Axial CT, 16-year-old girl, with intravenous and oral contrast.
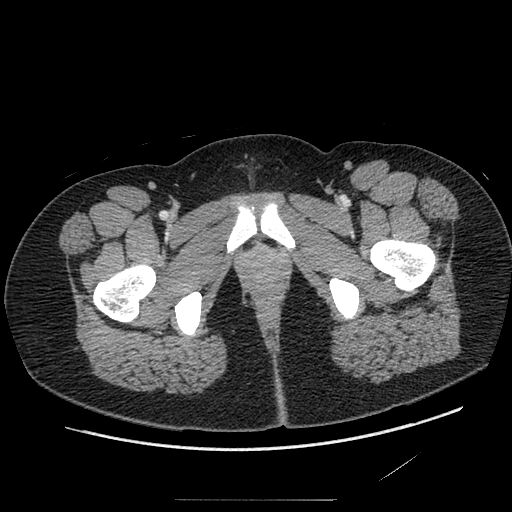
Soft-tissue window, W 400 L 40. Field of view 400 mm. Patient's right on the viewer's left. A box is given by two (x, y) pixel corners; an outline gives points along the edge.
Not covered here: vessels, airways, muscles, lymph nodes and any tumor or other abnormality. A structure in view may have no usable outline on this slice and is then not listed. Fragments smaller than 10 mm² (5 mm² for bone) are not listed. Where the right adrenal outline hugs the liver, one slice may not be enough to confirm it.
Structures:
Rectum: (254, 282)-(276, 302); about 2.3 cm² on this slice
Right proximal femur: (93, 266)-(155, 322); about 14.2 cm² on this slice
Left proximal femur: (370, 240)-(435, 291); about 14.3 cm² on this slice
Other bones: (175, 291)-(202, 335); outline (240, 206) (248, 209) (254, 216) (256, 232) (237, 247) (229, 251) (227, 248) (227, 242) (236, 224) (238, 215) (240, 213); outline (271, 203) (273, 203) (276, 206) (278, 217) (292, 237) (295, 243) (293, 247) (288, 248) (262, 231) (261, 217) (265, 211) (265, 207); (329, 278)-(359, 318)
Outer skin contour: outline (244, 134) (292, 136) (323, 150) (347, 142) (407, 144) (442, 156) (473, 176) (497, 208) (511, 240) (509, 296) (485, 365) (473, 375) (428, 397) (366, 419) (312, 429) (276, 427) (258, 433) (234, 432) (227, 435) (174, 431) (123, 421) (81, 407) (40, 386) (28, 371) (14, 338) (4, 302) (4, 286) (14, 253) (41, 210) (64, 189) (85, 178) (129, 166) (171, 164) (202, 146)